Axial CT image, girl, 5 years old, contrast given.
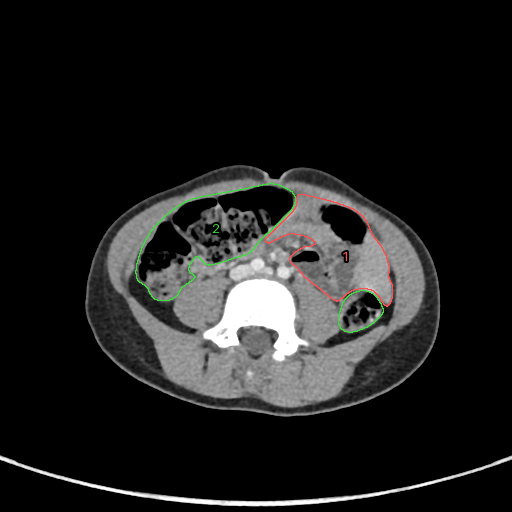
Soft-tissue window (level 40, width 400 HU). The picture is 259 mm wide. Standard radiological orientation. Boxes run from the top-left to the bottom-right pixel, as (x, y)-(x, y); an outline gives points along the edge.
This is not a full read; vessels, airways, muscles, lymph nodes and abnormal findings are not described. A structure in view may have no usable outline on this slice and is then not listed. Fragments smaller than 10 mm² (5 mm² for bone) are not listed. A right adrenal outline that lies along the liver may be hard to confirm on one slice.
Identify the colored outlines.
1: small intestine
2: large intestine
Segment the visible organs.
- Small intestine: outline (298, 194) (343, 204) (364, 217) (389, 265) (392, 298) (387, 306) (366, 288) (354, 289) (336, 301) (304, 277) (289, 257) (298, 249) (314, 244) (310, 238) (290, 233) (269, 243) (265, 241) (293, 210); 20.3 cm²
- Large intestine: outline (268, 183) (292, 191) (295, 202) (250, 252) (209, 265) (196, 256) (188, 268) (195, 277) (169, 300) (154, 299) (137, 280) (136, 263) (146, 237) (176, 206) (192, 198); (338, 290)-(383, 332); 29.3 cm²
- Bones: outline (247, 280) (277, 282) (291, 295) (295, 310) (293, 327) (302, 342) (292, 353) (280, 360) (274, 357) (278, 334) (269, 327) (243, 325) (236, 331) (238, 342) (226, 347) (221, 347) (205, 336) (206, 331) (221, 321) (230, 292)
- Skin surface: outline (230, 165) (251, 166) (270, 174) (301, 167) (322, 170) (395, 214) (418, 235) (429, 252) (437, 275) (439, 321) (429, 353) (409, 377) (389, 391) (362, 403) (317, 414) (281, 416) (215, 409) (178, 399) (134, 378) (107, 356) (92, 333) (85, 310) (88, 274) (102, 237) (117, 218) (142, 200)